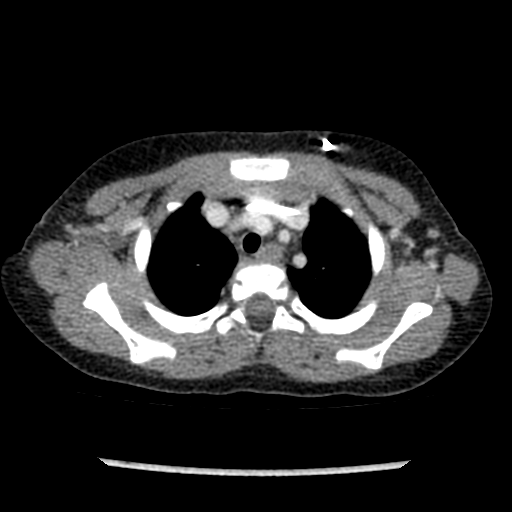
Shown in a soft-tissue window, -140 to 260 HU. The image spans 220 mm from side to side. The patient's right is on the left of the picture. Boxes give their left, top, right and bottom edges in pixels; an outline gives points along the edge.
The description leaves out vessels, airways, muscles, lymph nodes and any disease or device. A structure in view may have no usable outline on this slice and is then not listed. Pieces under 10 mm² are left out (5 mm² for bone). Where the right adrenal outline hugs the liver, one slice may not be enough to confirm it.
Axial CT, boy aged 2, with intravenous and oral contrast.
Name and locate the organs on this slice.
| Label | Position |
|---|---|
| Vertebral canal | left=245, top=292, right=274, bottom=329 |
| Right lung | outline (197, 194) (201, 197) (197, 209) (201, 220) (226, 239) (236, 258) (215, 302) (200, 313) (184, 315) (160, 298) (150, 279) (148, 267) (154, 246) (169, 219) |
| Left lung | outline (321, 202) (327, 202) (351, 223) (364, 240) (369, 259) (369, 277) (365, 286) (353, 306) (338, 317) (325, 317) (313, 311) (302, 300) (289, 275) (290, 270) (301, 272) (308, 264) (304, 235) (312, 221) (313, 210) |
| Esophagus | left=258, top=244, right=283, bottom=264 |
| Bone | outline (102, 282) (107, 285) (107, 292) (118, 309) (121, 319) (135, 332) (152, 340) (167, 343) (175, 350) (175, 355) (172, 358) (157, 356) (140, 363) (131, 360) (130, 349) (122, 335) (96, 311) (87, 308) (83, 304) (87, 294); left=134, top=227, right=150, bottom=271; outline (145, 301) (166, 312) (182, 317) (198, 316) (215, 307) (220, 307) (224, 305) (226, 307) (225, 310) (212, 322) (208, 329) (197, 333) (177, 333) (161, 325) (150, 314) (144, 304); left=168, top=203, right=178, bottom=209; left=216, top=308, right=245, bottom=333; left=230, top=158, right=289, bottom=180; left=232, top=264, right=287, bottom=300; left=273, top=306, right=303, bottom=332; outline (295, 298) (297, 298) (313, 314) (325, 320) (338, 320) (344, 318) (359, 311) (372, 302) (375, 304) (375, 308) (369, 319) (353, 331) (343, 334) (321, 333) (312, 327) (309, 322) (302, 316) (293, 310) (291, 304); outline (414, 302) (428, 304) (432, 308) (431, 313) (414, 322) (389, 345) (383, 354) (381, 364) (378, 368) (368, 368) (359, 362) (351, 360) (338, 360) (336, 358) (336, 354) (341, 349) (364, 350) (380, 344) (387, 339) (400, 322) (406, 309); left=345, top=209, right=352, bottom=215; left=369, top=226, right=384, bottom=272 |
| Body surface (skin) | outline (202, 130) (354, 133) (381, 140) (406, 155) (426, 177) (474, 247) (487, 274) (491, 306) (485, 325) (474, 342) (430, 381) (410, 391) (383, 397) (293, 398) (260, 394) (161, 393) (98, 379) (54, 353) (23, 324) (1, 295) (1, 260) (24, 240) (59, 195) (106, 153) (149, 136) |